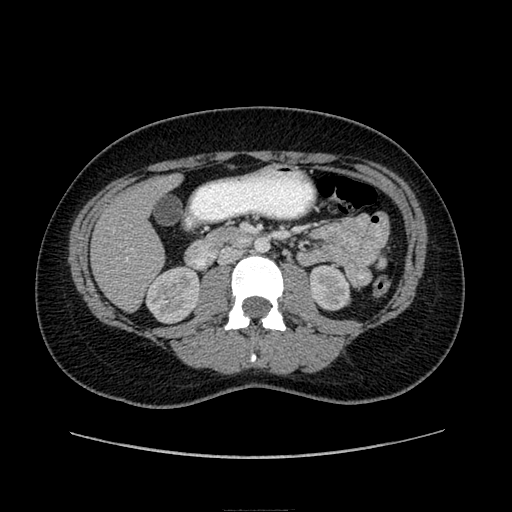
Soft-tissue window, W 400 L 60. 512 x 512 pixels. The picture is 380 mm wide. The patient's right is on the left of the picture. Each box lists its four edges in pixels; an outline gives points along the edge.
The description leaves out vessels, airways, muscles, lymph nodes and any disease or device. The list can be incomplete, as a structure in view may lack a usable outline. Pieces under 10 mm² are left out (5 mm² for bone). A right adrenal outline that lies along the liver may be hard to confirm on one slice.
Axial CT, 15 y, female, IV and oral contrast given.
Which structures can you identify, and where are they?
Liver: outline (174, 173) (181, 174) (182, 181) (155, 201) (147, 219) (163, 245) (165, 261) (149, 282) (139, 307) (126, 313) (103, 293) (95, 279) (90, 262) (94, 228) (117, 194) (147, 179). The right kidney is at left=146, top=267, right=199, bottom=323. Gallbladder: left=154, top=194, right=182, bottom=225. The stomach is at outline (273, 163) (293, 164) (312, 181) (316, 198) (306, 215) (283, 220) (260, 214) (243, 214) (224, 221) (208, 222) (189, 232) (182, 228) (188, 200) (199, 186) (213, 180) (246, 174). The duodenum is at outline (220, 228) (252, 233) (254, 235) (253, 243) (249, 248) (245, 249) (223, 246) (211, 266) (204, 271) (199, 271) (189, 265) (186, 262) (188, 250) (195, 243). Small intestine at outline (377, 210) (387, 214) (389, 234) (383, 263) (369, 266) (372, 278) (368, 285) (362, 288) (353, 287) (344, 267) (332, 261) (309, 266) (301, 264) (298, 256) (306, 248) (311, 232) (316, 227) (361, 213) (371, 215). The left kidney is at left=310, top=266, right=350, bottom=309. Large intestine: left=317, top=172, right=378, bottom=215; left=372, top=274, right=390, bottom=302. Bones: outline (251, 256) (259, 256) (270, 260) (281, 273) (283, 289) (281, 295) (276, 298) (276, 308) (285, 326) (283, 330) (263, 326) (262, 319) (268, 314) (273, 305) (268, 299) (260, 295) (251, 295) (242, 301) (243, 315) (249, 319) (249, 323) (245, 327) (225, 328) (236, 299) (232, 292) (232, 274) (240, 261). Skin surface at outline (242, 106) (313, 110) (364, 124) (403, 148) (435, 187) (449, 213) (459, 244) (465, 287) (463, 312) (446, 356) (414, 387) (388, 399) (353, 404) (321, 401) (265, 387) (248, 387) (182, 407) (150, 409) (93, 393) (71, 379) (51, 356) (36, 313) (36, 267) (48, 223) (77, 175) (103, 149) (142, 126) (192, 112).